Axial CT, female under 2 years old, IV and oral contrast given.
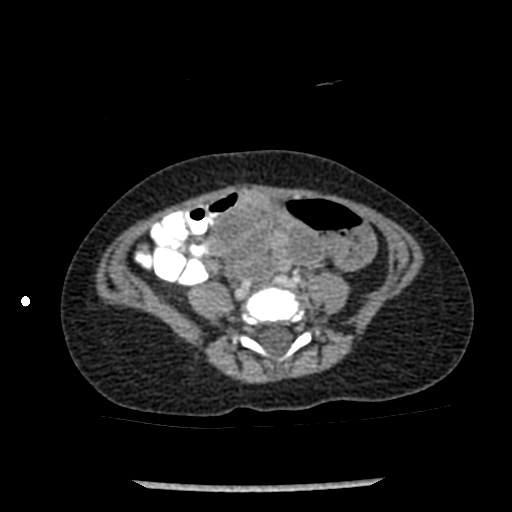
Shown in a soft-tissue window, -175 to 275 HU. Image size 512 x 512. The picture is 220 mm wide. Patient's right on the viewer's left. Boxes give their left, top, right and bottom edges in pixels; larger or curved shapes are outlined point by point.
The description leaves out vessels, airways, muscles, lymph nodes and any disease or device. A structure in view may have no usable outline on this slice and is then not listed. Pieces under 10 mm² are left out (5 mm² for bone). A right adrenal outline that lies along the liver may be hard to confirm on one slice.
Structures:
The large intestine is at left=133, top=241, right=151, bottom=269; left=333, top=236, right=376, bottom=271. Small intestine at outline (237, 189) (263, 190) (289, 197) (326, 196) (357, 211) (374, 232) (352, 239) (328, 261) (295, 265) (287, 272) (280, 271) (260, 283) (245, 279) (233, 288) (225, 277) (216, 276) (186, 286) (157, 277) (153, 269) (154, 242) (149, 234) (150, 226) (170, 214). The bones are at left=240, top=336, right=264, bottom=354; left=243, top=287, right=303, bottom=323; left=286, top=332, right=310, bottom=355. Skin surface: outline (263, 149) (304, 152) (342, 164) (401, 199) (436, 229) (461, 264) (472, 296) (471, 334) (461, 358) (433, 385) (411, 395) (378, 402) (335, 402) (296, 411) (245, 410) (214, 417) (177, 417) (134, 411) (108, 400) (79, 371) (62, 329) (62, 288) (81, 242) (115, 201) (158, 170) (197, 156).